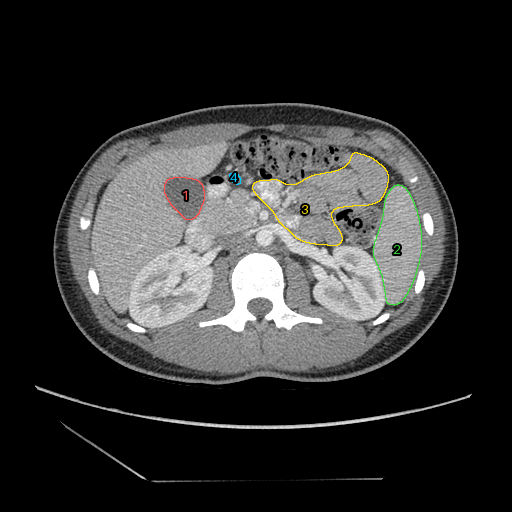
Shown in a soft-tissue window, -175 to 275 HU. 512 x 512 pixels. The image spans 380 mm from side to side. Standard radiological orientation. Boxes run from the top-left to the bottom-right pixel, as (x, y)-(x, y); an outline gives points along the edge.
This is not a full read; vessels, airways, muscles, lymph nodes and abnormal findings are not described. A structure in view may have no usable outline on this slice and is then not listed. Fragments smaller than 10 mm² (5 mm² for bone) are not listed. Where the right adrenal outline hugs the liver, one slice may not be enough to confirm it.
Transverse CT slice, boy aged 15, IV and oral contrast given.
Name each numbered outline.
1: gallbladder
2: spleen
3: small intestine
4: stomach
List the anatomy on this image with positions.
Spinal canal: outline (254, 298) (268, 299) (272, 304) (271, 309) (263, 314) (254, 314) (250, 312) (247, 308) (247, 303). Liver: outline (216, 141) (225, 141) (227, 146) (221, 159) (207, 174) (201, 177) (172, 175) (165, 180) (163, 194) (185, 221) (181, 237) (175, 245) (156, 253) (138, 268) (128, 287) (126, 311) (116, 312) (102, 289) (91, 253) (94, 221) (105, 190) (120, 170) (152, 152) (188, 149). Gallbladder: outline (173, 177) (186, 177) (196, 179) (203, 186) (204, 200) (199, 213) (192, 219) (185, 219) (170, 204) (164, 193) (164, 184) (166, 180). Spleen at outline (397, 184) (406, 188) (417, 210) (421, 230) (421, 253) (411, 287) (403, 300) (394, 305) (386, 302) (382, 276) (373, 256) (373, 246) (382, 219) (385, 197). Stomach: (229, 173)-(241, 184). Pancreas: outline (238, 188) (243, 188) (248, 191) (258, 213) (257, 221) (251, 227) (219, 235) (216, 233) (213, 226) (203, 217) (202, 210) (208, 202) (216, 202) (225, 199). Duodenum: outline (193, 221) (205, 222) (214, 232) (215, 237) (213, 240) (202, 245) (188, 242) (184, 237) (184, 231) (187, 224); outline (213, 174) (221, 174) (229, 182) (229, 191) (227, 195) (222, 199) (212, 199) (207, 195) (206, 179). The small intestine is at outline (354, 152) (369, 156) (381, 164) (387, 171) (388, 182) (379, 201) (333, 210) (332, 219) (342, 236) (337, 245) (309, 243) (296, 238) (252, 189) (253, 183) (259, 180) (277, 179) (295, 184) (311, 175) (337, 170) (349, 161). Large intestine at outline (261, 133) (276, 134) (307, 144) (337, 146) (346, 151) (345, 160) (332, 169) (311, 173) (292, 183) (278, 177) (250, 177) (231, 163) (228, 149) (236, 140); outline (374, 206) (380, 209) (380, 220) (371, 245) (367, 248) (361, 248) (352, 245) (335, 221) (333, 217) (334, 213) (343, 208). The right kidney is at outline (182, 245) (191, 249) (189, 268) (193, 272) (204, 267) (212, 269) (211, 284) (204, 303) (170, 325) (149, 328) (138, 324) (129, 312) (129, 293) (134, 277) (155, 256). Left kidney: outline (338, 246) (365, 251) (377, 268) (384, 303) (378, 314) (370, 319) (362, 321) (344, 319) (322, 307) (312, 295) (312, 289) (318, 280) (314, 278) (309, 281) (305, 267) (311, 267) (314, 263) (328, 276) (333, 275) (335, 271) (329, 264) (333, 260) (333, 251). Bones: (80, 219)-(89, 228); (88, 271)-(99, 292); (129, 324)-(141, 331); outline (252, 253) (266, 254) (277, 262) (283, 276) (285, 304) (298, 314) (318, 318) (320, 320) (318, 323) (303, 321) (290, 328) (278, 326) (266, 316) (272, 308) (272, 303) (265, 297) (254, 297) (247, 304) (247, 309) (253, 318) (248, 320) (241, 330) (237, 331) (220, 323) (201, 324) (224, 316) (234, 306) (232, 272) (242, 258); (376, 314)-(387, 323); (415, 272)-(424, 291); (424, 214)-(433, 233). Skin surface: outline (280, 102) (326, 106) (384, 121) (402, 132) (426, 159) (447, 195) (457, 232) (455, 276) (437, 317) (395, 359) (367, 373) (335, 381) (307, 383) (279, 377) (254, 377) (222, 385) (179, 383) (139, 373) (110, 359) (87, 339) (72, 319) (62, 299) (54, 269) (56, 223) (78, 173) (106, 140) (128, 128) (202, 108).